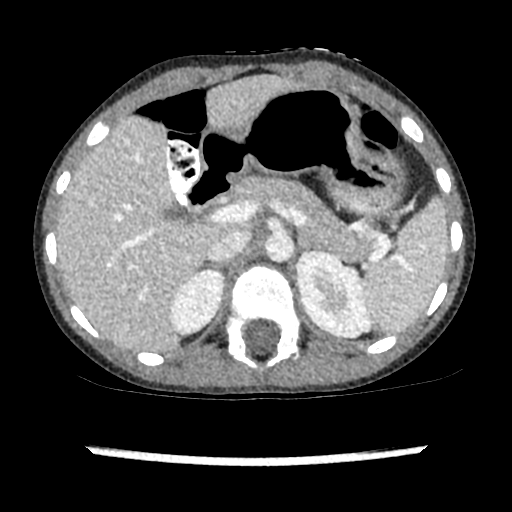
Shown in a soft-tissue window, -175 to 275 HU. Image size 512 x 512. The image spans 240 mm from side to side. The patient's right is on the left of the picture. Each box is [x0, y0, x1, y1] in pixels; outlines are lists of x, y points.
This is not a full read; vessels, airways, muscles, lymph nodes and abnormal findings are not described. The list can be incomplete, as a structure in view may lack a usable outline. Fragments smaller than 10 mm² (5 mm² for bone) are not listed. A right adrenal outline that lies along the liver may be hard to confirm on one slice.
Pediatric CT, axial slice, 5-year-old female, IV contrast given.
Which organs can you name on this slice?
Spinal canal, liver, gallbladder, spleen, stomach, pancreas, duodenum, large intestine, right kidney and left kidney.
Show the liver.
Outline 126,117 151,120 161,131 164,178 173,196 173,202 160,212 164,221 205,224 246,221 251,227 216,237 210,243 203,263 173,294 166,322 180,339 180,344 172,352 131,351 103,336 73,299 58,261 58,220 68,184 86,155; outline 263,74 275,74 290,78 298,81 299,85 280,89 267,96 256,107 245,129 240,133 211,127 209,88 233,80; 58.8 cm².
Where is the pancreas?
Outline 248,175 280,178 304,185 368,244 369,253 359,261 349,262 329,251 299,246 296,242 297,229 308,219 301,210 272,198 232,199 238,183; 9.6 cm².
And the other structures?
Spinal canal: [244, 319, 280, 354]
Gallbladder: [162, 206, 188, 221]
Spleen: outline 434,193 443,204 448,234 441,279 425,308 410,326 392,335 377,335 363,277 371,266 395,251 394,242 402,227; 15.8 cm²
Stomach: outline 304,86 332,88 353,101 360,134 386,149 407,176 407,193 397,208 375,216 350,211 329,197 322,181 312,172 298,176 256,172 233,179 202,165 200,147 207,131 241,135 268,98 284,90; 33.1 cm²
Duodenum: outline 202,169 208,170 235,183 227,193 219,196 207,207 199,211 194,209 189,204 187,198 187,191 195,182; 2.6 cm²
Large intestine: outline 196,88 207,90 209,124 200,139 199,172 185,191 185,198 192,210 188,211 176,203 168,185 161,127 149,117 131,113 152,100; outline 359,102 365,102 380,111 398,130 399,147 396,151 392,151 377,141 366,137 360,131 357,105; 12.8 cm²
Right kidney: outline 204,268 218,270 223,276 223,293 219,307 209,323 202,329 189,335 181,335 171,327 168,321 170,307 182,285 192,275; 5.8 cm²
Left kidney: outline 305,251 325,252 338,258 342,264 352,265 357,269 371,324 369,332 362,332 358,337 349,339 332,335 312,322 300,299 295,271 296,262; 10.7 cm²
Bones: [45, 233, 56, 263]; [56, 171, 70, 193]; [71, 306, 98, 337]; [87, 122, 108, 145]; [138, 352, 163, 366]; outline 255,266 275,270 287,281 292,293 293,310 299,322 295,342 297,356 293,352 270,366 267,363 277,355 277,345 281,337 281,328 272,319 248,318 240,328 245,345 244,354 256,367 237,360 228,350 227,328 230,318 237,316 232,307 232,290 242,274; [367, 336, 395, 353]; [401, 117, 423, 142]; [426, 282, 446, 315]; [436, 168, 450, 192]; [450, 221, 462, 250]
Skin surface: outline 289,48 329,50 360,62 406,95 443,140 463,180 475,233 471,275 456,312 440,335 409,363 382,379 352,389 209,395 157,391 116,377 90,359 66,336 53,317 38,280 34,259 34,221 42,186 54,160 72,134 102,102 131,78 155,64 182,56